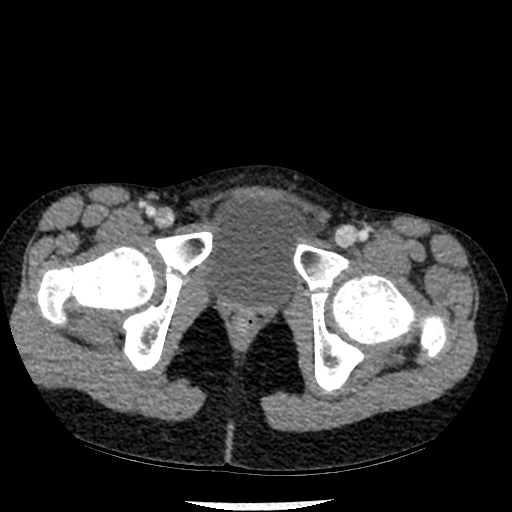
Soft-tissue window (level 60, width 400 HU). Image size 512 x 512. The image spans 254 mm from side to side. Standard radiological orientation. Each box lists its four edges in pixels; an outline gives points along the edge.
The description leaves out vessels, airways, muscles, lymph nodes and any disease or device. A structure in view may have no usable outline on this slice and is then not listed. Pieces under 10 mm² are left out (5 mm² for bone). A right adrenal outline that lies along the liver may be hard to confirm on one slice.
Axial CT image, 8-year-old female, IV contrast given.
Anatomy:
| Label | Position |
|---|---|
| Right proximal femur | outline (118, 247) (134, 248) (148, 260) (154, 277) (151, 297) (136, 307) (114, 309) (82, 305) (74, 295) (70, 295) (61, 305) (65, 320) (58, 324) (49, 321) (38, 301) (44, 273) (49, 269) (90, 262) |
| Urinary bladder | outline (247, 196) (286, 202) (297, 208) (307, 220) (303, 236) (291, 257) (294, 272) (291, 295) (278, 306) (232, 303) (218, 297) (212, 289) (211, 272) (222, 214) (231, 202) |
| Rectum | left=230, top=310, right=258, bottom=341 |
| Left proximal femur | outline (365, 274) (377, 275) (390, 281) (410, 305) (413, 320) (404, 333) (379, 343) (367, 344) (349, 336) (334, 319) (332, 302) (338, 289) (348, 280); left=420, top=315, right=445, bottom=357 |
| Other bones | outline (202, 231) (211, 234) (211, 250) (200, 263) (185, 274) (171, 268) (170, 272) (182, 283) (162, 351) (154, 365) (149, 369) (139, 370) (125, 354) (126, 330) (123, 324) (130, 316) (143, 312) (152, 305) (159, 306) (164, 299) (167, 265) (155, 242) (158, 239); outline (300, 244) (332, 252) (348, 262) (347, 267) (332, 279) (331, 285) (325, 290) (327, 296) (324, 302) (324, 323) (329, 333) (335, 334) (357, 348) (363, 357) (353, 367) (345, 381) (338, 388) (330, 391) (317, 382) (314, 367) (311, 298) (312, 294) (322, 293) (325, 290) (323, 287) (311, 290) (297, 270) (294, 256) |
| Outer skin contour | outline (245, 165) (272, 165) (295, 170) (366, 206) (441, 222) (470, 237) (492, 262) (507, 297) (493, 349) (462, 405) (425, 443) (366, 463) (312, 471) (255, 471) (177, 465) (123, 455) (84, 441) (65, 425) (38, 389) (22, 359) (1, 300) (1, 232) (33, 201) (66, 186) (97, 182) (164, 186) (215, 170) |